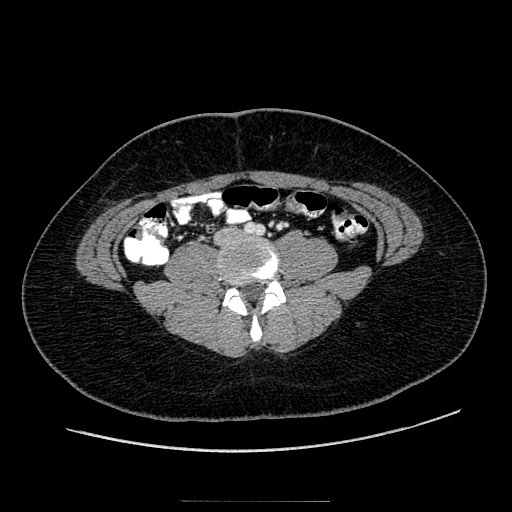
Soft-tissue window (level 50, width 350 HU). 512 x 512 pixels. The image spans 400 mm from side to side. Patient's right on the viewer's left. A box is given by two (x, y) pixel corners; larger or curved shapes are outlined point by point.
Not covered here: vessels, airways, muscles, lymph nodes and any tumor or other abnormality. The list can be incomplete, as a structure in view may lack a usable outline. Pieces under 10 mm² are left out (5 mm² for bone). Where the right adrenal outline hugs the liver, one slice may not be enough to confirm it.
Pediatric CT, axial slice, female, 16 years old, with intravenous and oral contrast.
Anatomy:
- Small intestine: outline (212, 192) (219, 193) (218, 198) (223, 206) (229, 209) (245, 210) (249, 213) (250, 219) (242, 223) (229, 223) (221, 214) (215, 215) (206, 203) (197, 202) (194, 203) (190, 209) (191, 215) (188, 222) (181, 224) (176, 220) (170, 204) (172, 200); 7.8 cm²
- Large intestine: outline (159, 202) (165, 202) (168, 206) (167, 235) (163, 241) (168, 251) (167, 260) (160, 265) (153, 266) (131, 261) (124, 253) (124, 239) (126, 234) (149, 207); outline (237, 184) (256, 184) (276, 188) (279, 191) (279, 199) (277, 205) (274, 208) (268, 210) (225, 205) (220, 198) (221, 193) (226, 188); outline (299, 189) (313, 190) (324, 194) (327, 198) (327, 206) (324, 211) (318, 216) (311, 217) (303, 213) (294, 212) (288, 209) (286, 207) (286, 201) (289, 194) (292, 191); outline (338, 206) (342, 206) (354, 213) (362, 213) (367, 217) (368, 227) (361, 235) (355, 239) (353, 245) (346, 246) (342, 241) (336, 237) (334, 233) (332, 222) (330, 220) (330, 214); 33.3 cm²
- Bones: outline (232, 288) (237, 290) (238, 295) (245, 306) (246, 313) (243, 315) (231, 310) (226, 305) (225, 306) (223, 304) (226, 292); outline (254, 316) (256, 317) (258, 325) (261, 330) (261, 335) (257, 340) (254, 340) (250, 334) (252, 328) (252, 320); outline (273, 255) (276, 261) (276, 269) (273, 274) (270, 277) (264, 279) (261, 279) (254, 275) (265, 265) (268, 259) (271, 258); outline (274, 281) (276, 281) (280, 285) (285, 296) (285, 301) (281, 302) (278, 306) (275, 305) (263, 312) (262, 309) (266, 294) (265, 290) (268, 287) (268, 285)
- Skin surface: outline (256, 108) (313, 112) (356, 126) (405, 154) (444, 188) (470, 221) (481, 245) (487, 272) (483, 310) (469, 344) (455, 361) (425, 381) (381, 403) (334, 415) (253, 421) (160, 421) (124, 413) (88, 398) (45, 361) (24, 319) (24, 273) (42, 233) (64, 203) (104, 161) (137, 135) (184, 116)